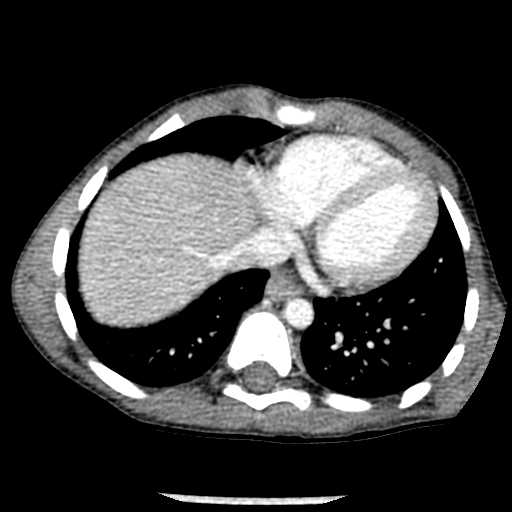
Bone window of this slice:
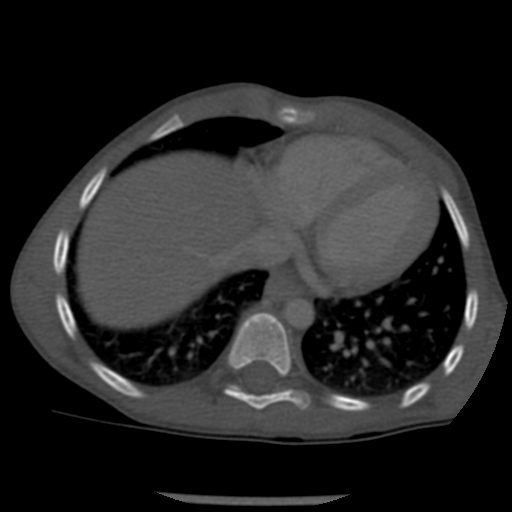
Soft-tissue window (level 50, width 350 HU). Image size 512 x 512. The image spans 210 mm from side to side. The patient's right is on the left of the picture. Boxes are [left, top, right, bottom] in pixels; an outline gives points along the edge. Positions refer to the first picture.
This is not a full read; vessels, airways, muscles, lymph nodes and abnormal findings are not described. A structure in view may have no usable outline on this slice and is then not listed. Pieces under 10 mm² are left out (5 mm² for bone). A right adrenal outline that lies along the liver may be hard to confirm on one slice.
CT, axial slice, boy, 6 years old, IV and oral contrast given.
Structures:
Right lung: outline 71,267 75,274 76,292 87,313 98,324 116,329 146,327 176,316 231,274 260,269 268,275 260,299 243,311 228,344 205,371 179,383 152,386 133,381 115,371 100,360 85,342 71,304; outline 215,116 244,116 265,120 277,126 282,133 275,139 242,150 231,159 198,151 181,151 160,155 126,168 122,167 124,161 140,147 193,122. Liver: outline 180,152 208,154 237,167 244,179 257,227 219,252 216,260 226,274 177,311 140,325 104,324 88,310 78,279 80,245 88,214 103,191 123,173 150,160. Spinal canal: [243, 363, 275, 392]. Heart at outline 324,128 358,130 391,144 426,172 436,192 435,223 417,255 382,285 352,295 334,295 314,289 289,272 270,243 251,190 250,170 266,146 295,132. Esophagus: [274, 280, 303, 300]. Left lung: outline 445,215 451,221 461,251 465,300 459,327 441,361 428,373 403,384 373,380 364,357 357,369 339,384 315,377 304,360 302,340 316,320 318,304 322,301 336,304 346,299 360,306 363,296 394,283 429,246 441,217 with a hole 387,316 392,317 394,330 376,334 373,329 with a hole 336,329 345,333 348,345 356,339 359,347 356,356 345,358 329,349. The bones are at [52, 228, 68, 275]; [55, 292, 75, 338]; [78, 167, 106, 209]; outline 91,361 101,364 121,376 142,392 144,396 132,397 114,389 92,369 89,364; [149, 114, 183, 139]; outline 229,385 236,385 242,391 257,396 263,394 270,394 284,389 291,389 307,394 309,397 309,403 306,408 301,409 292,402 284,400 270,403 261,409 256,409 244,401 224,393 224,390; outline 258,312 266,312 275,318 286,333 290,354 290,368 285,375 281,375 265,360 255,359 238,369 232,367 228,362 228,356 240,326 249,316; [277, 106, 314, 123]; [327, 394, 369, 411]; [400, 382, 430, 407]; outline 441,187 446,189 450,194 467,226 467,230 469,233 469,245 466,249 462,244 450,212 442,196; [443, 344, 463, 375]; [464, 289, 478, 330]. Skin surface at outline 235,83 264,86 298,96 349,97 377,104 424,131 459,167 471,193 506,308 497,339 477,383 460,408 447,420 429,426 365,433 332,442 210,437 165,429 125,415 71,380 43,357 24,332 12,303 14,268 30,234 66,186 99,152 161,106 192,92.